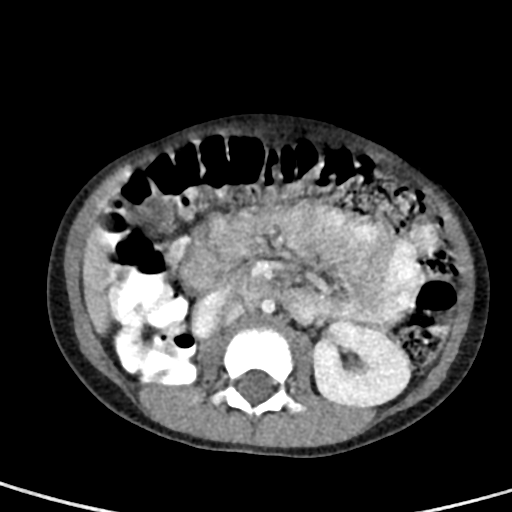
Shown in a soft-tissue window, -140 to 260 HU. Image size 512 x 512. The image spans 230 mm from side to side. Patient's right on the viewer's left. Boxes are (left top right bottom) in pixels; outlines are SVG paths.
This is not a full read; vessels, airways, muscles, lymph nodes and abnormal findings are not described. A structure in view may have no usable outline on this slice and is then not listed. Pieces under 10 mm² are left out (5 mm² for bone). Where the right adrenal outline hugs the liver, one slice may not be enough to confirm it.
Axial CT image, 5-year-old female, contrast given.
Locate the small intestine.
Outline M290 199L320 200L375 222L399 238L406 236L420 218L439 233V242L414 256L421 277L405 311L386 322L384 332L345 318L329 322L314 318L303 328L275 298L262 299L254 307L246 308L228 285H219L196 297L189 296L180 282L170 277L166 255L170 242L208 210Z; 48.8 cm².
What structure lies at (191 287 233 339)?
Duodenum.
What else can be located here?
- Liver: (83 234 108 334); 3.9 cm²
- Gallbladder: (143 198 172 227); 1.4 cm²
- Large intestine: outline M225 132L255 135L282 144L306 137L366 154L390 175L425 193L441 212L445 226L439 229L420 216L406 234L398 235L373 219L323 199L305 196L215 206L185 224L166 198L158 195L148 199L141 209V217L146 224L169 232L165 247L167 275L174 289L190 301L185 326L196 340L195 351L189 360L195 365L197 378L189 384L139 381L125 370L114 347V336L121 323L112 317L108 309V264L95 229L97 218L127 177L145 160L171 146Z; outline M438 244L448 247L455 256L460 271L459 294L443 349L421 373L415 375L408 354L388 335L385 327L400 318L414 300L423 276L416 256Z; 72.4 cm²
- Left kidney: outline M337 321H348L373 330L403 350L410 374L397 395L378 405L357 407L332 401L320 393L314 376L313 352L325 328Z; 13.2 cm²
- Bones: outline M229 387H232L253 409L268 400L282 388L285 394L296 404H299L302 408L298 411L292 410L287 403H284L278 410H266L259 414H256L255 412L248 413L238 407L231 406L227 402L225 396H222L217 402H215L214 397L218 393L224 391Z; outline M253 329L258 331L271 330L286 341L291 369L282 383L266 371L258 368H250L237 377H230L224 363L227 347L240 332Z
- Skin surface: outline M258 111L286 112L335 122L367 132L395 146L436 178L456 199L475 228L487 261L489 305L485 330L475 358L459 384L441 403L411 425L342 453L322 457H271L201 449L152 433L121 417L92 394L64 358L49 320L46 287L54 237L68 205L83 185L105 164L132 149L207 120Z